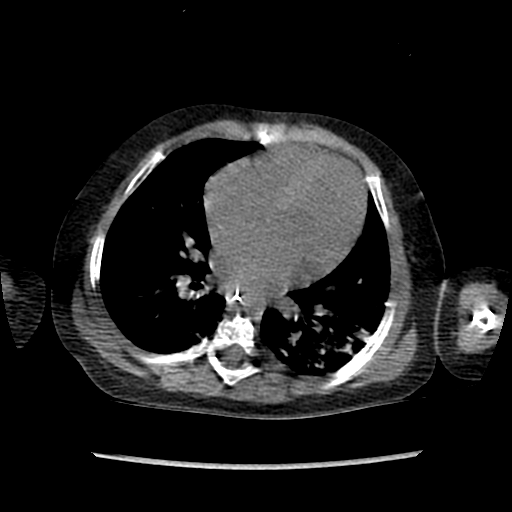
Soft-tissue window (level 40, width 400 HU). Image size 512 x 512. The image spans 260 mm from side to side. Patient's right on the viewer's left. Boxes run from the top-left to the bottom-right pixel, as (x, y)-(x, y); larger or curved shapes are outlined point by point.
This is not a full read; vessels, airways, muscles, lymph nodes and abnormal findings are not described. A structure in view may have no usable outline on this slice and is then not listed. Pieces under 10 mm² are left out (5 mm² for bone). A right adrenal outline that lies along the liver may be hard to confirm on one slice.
Pediatric CT, axial slice, 2 y, female.
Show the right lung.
Outline (208, 138) (247, 142) (249, 151) (226, 161) (203, 184) (201, 199) (209, 236) (207, 253) (196, 247) (196, 241) (185, 230) (181, 231) (185, 248) (178, 252) (179, 255) (196, 264) (204, 262) (209, 269) (199, 282) (200, 286) (191, 287) (194, 280) (188, 273) (173, 273) (169, 278) (181, 300) (194, 302) (213, 293) (225, 302) (209, 334) (202, 335) (196, 331) (197, 341) (178, 351) (150, 351) (129, 339) (106, 307) (100, 285) (104, 244) (116, 215) (148, 176) (174, 151).
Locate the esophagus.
At (230, 289)-(246, 303).
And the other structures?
- Heart: outline (282, 142) (313, 144) (353, 161) (361, 169) (367, 187) (365, 215) (359, 237) (329, 272) (307, 285) (278, 295) (255, 298) (240, 286) (222, 284) (214, 273) (203, 203) (204, 186) (213, 173) (232, 160)
- Vertebral canal: (220, 344)-(243, 366)
- Left lung: outline (369, 197) (383, 223) (389, 249) (390, 289) (381, 319) (374, 331) (363, 329) (359, 333) (362, 347) (337, 369) (319, 376) (293, 373) (260, 340) (262, 316) (268, 307) (275, 308) (286, 318) (298, 316) (298, 307) (289, 292) (322, 278) (347, 255) (361, 233)
- Bone: (90, 238)-(102, 283); (127, 167)-(144, 190); outline (204, 340) (205, 345) (202, 348) (202, 351) (191, 359) (178, 360) (169, 363) (155, 363) (147, 361) (145, 359) (156, 358) (161, 356) (171, 356) (175, 354) (185, 354) (190, 349) (194, 349) (197, 346) (199, 346); (151, 152)-(163, 164); outline (238, 315) (243, 319) (247, 319) (253, 328) (250, 339) (253, 344) (246, 347) (249, 351) (246, 351) (242, 345) (234, 341) (229, 344) (224, 343) (220, 346) (214, 346) (209, 354) (216, 358) (219, 364) (227, 370) (243, 370) (250, 367) (256, 371) (240, 377) (233, 383) (228, 383) (210, 362) (210, 356) (207, 350) (208, 347) (213, 343) (218, 327) (223, 322) (226, 322); (258, 130)-(273, 143); outline (390, 315) (391, 323) (387, 330) (387, 333) (379, 347) (372, 354) (371, 357) (347, 379) (339, 383) (329, 385) (336, 378) (336, 374) (338, 371) (366, 345) (367, 342) (365, 339) (372, 336) (378, 329) (382, 321) (384, 319) (387, 321); outline (372, 176) (376, 176) (379, 179) (380, 190) (385, 210) (387, 213) (387, 224) (385, 223) (382, 217) (383, 214) (378, 210) (379, 207) (376, 204) (377, 200) (374, 199) (372, 195) (372, 189) (369, 182) (366, 179); outline (482, 306) (485, 306) (495, 316) (497, 322) (495, 326) (485, 331) (482, 331) (482, 329) (477, 325) (473, 325) (471, 327) (470, 326) (475, 311) (481, 311) (483, 309)
- Body surface (skin): outline (200, 104) (323, 114) (354, 124) (391, 148) (407, 166) (425, 198) (448, 264) (454, 268) (486, 266) (510, 274) (510, 300) (482, 371) (469, 379) (437, 372) (408, 397) (384, 405) (317, 417) (252, 419) (122, 402) (105, 393) (89, 378) (49, 325) (41, 326) (27, 339) (18, 338) (1, 301) (1, 257) (38, 272) (47, 271) (60, 226) (74, 199) (101, 162) (124, 139) (148, 122) (173, 110)